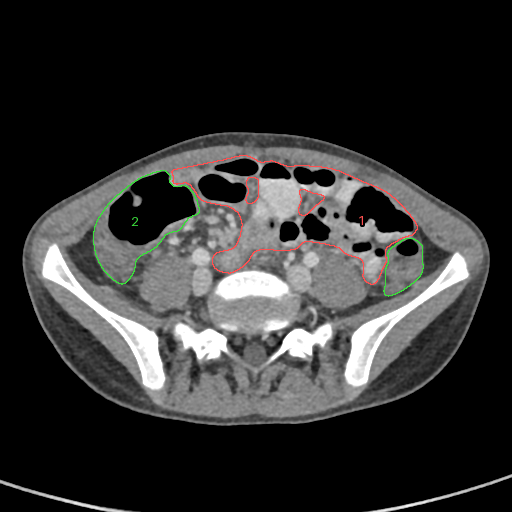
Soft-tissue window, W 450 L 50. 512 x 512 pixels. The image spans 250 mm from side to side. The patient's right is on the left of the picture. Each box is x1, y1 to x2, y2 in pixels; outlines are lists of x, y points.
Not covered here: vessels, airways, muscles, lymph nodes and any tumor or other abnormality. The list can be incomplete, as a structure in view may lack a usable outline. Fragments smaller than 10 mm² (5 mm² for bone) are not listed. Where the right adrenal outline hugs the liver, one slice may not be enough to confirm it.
CT, axial slice, 9 y, male, contrast given.
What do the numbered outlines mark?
1: small intestine
2: large intestine
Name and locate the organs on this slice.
Large intestine: outline [160, 170, 170, 175, 169, 181, 174, 186, 190, 188, 199, 212, 189, 217, 179, 230, 166, 234, 156, 247, 141, 255, 130, 278, 125, 283, 118, 283, 98, 262, 93, 244, 94, 226, 117, 194, 138, 178]; x1=383 y1=238 x2=423 y2=296
Small intestine: outline [239, 155, 287, 166, 309, 165, 339, 170, 389, 193, 410, 214, 417, 229, 412, 235, 386, 248, 386, 262, 373, 284, 364, 280, 363, 263, 359, 258, 333, 245, 311, 241, 290, 250, 260, 249, 239, 269, 230, 273, 219, 271, 214, 268, 212, 257, 236, 244, 242, 225, 240, 217, 226, 205, 201, 200, 189, 184, 173, 183, 171, 171] with a hole [249, 177, 258, 180, 258, 196, 251, 203, 245, 199] with a hole [301, 189, 324, 197, 304, 215, 298, 211]
Bones: outline [54, 244, 76, 281, 94, 300, 109, 311, 134, 321, 155, 334, 164, 375, 161, 387, 152, 389, 142, 382, 141, 372, 131, 348, 124, 337, 106, 319, 67, 288, 43, 276, 44, 259, 48, 249]; outline [180, 323, 189, 327, 197, 334, 204, 330, 212, 329, 223, 335, 226, 339, 227, 351, 220, 350, 219, 355, 214, 358, 208, 358, 208, 355, 206, 353, 201, 358, 198, 358, 195, 350, 191, 346, 185, 348, 181, 338, 176, 334, 175, 327]; x1=216 y1=271 x2=288 y2=299; x1=221 y1=324 x2=235 y2=329; x1=264 y1=320 x2=287 y2=331; outline [326, 324, 329, 324, 331, 327, 331, 335, 322, 346, 319, 343, 314, 343, 311, 347, 310, 355, 307, 353, 304, 357, 295, 356, 292, 355, 290, 351, 287, 349, 271, 360, 272, 356, 281, 347, 284, 338, 292, 330, 302, 329, 310, 334, 313, 334, 320, 327]; outline [455, 253, 458, 253, 464, 259, 467, 277, 429, 297, 397, 321, 379, 343, 371, 361, 367, 381, 356, 386, 349, 383, 345, 371, 354, 332, 363, 324, 396, 310, 416, 298, 436, 280]
Skin surface: outline [222, 132, 291, 134, 348, 148, 404, 176, 476, 225, 486, 242, 489, 256, 483, 291, 459, 347, 430, 381, 394, 401, 326, 419, 292, 424, 210, 425, 155, 417, 117, 405, 92, 390, 67, 366, 44, 332, 26, 286, 23, 250, 32, 226, 58, 202, 129, 164, 178, 142]